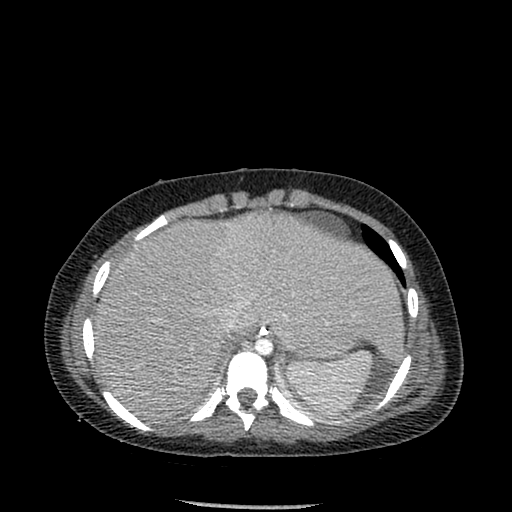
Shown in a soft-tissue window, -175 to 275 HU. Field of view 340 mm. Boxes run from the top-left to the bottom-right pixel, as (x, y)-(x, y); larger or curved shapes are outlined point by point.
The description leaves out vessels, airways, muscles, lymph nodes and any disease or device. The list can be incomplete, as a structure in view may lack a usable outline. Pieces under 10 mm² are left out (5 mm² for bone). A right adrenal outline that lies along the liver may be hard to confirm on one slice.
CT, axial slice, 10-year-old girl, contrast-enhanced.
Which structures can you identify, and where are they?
Liver: outline (266, 211) (282, 212) (327, 236) (352, 245) (386, 270) (395, 286) (401, 309) (404, 337) (401, 360) (397, 364) (392, 363) (370, 341) (354, 333) (339, 333) (305, 345) (287, 346) (278, 339) (270, 321) (256, 320) (247, 327) (230, 332) (223, 339) (205, 387) (183, 411) (164, 418) (144, 417) (131, 411) (108, 387) (95, 349) (96, 312) (118, 265) (141, 240) (174, 224) (192, 220) (226, 221); 172.3 cm²
Spinal canal: (237, 388)-(256, 405)
Esophagus: (253, 322)-(272, 337); 1.1 cm²
Spleen: outline (361, 350) (371, 353) (371, 371) (358, 397) (344, 411) (334, 414) (317, 411) (294, 390) (288, 381) (286, 370) (291, 364) (334, 361); 16.3 cm²
Heart: (301, 210)-(350, 236); 3.6 cm²
Stomach: (301, 336)-(353, 360); 3.8 cm²
Left lung: outline (363, 226) (370, 228) (385, 241) (401, 271) (400, 276) (367, 244) (363, 236); 2.9 cm²
Bones: (82, 319)-(94, 357); outline (106, 262) (109, 263) (109, 272) (103, 285) (95, 293) (93, 290) (93, 285) (96, 274) (101, 266); outline (105, 392) (109, 392) (148, 429) (140, 429) (117, 415) (106, 401) (104, 396); outline (161, 216) (163, 216) (166, 219) (167, 222) (165, 224) (158, 227) (142, 238) (136, 238) (136, 236) (142, 230); outline (243, 351) (249, 351) (257, 355) (265, 365) (265, 383) (268, 390) (264, 397) (267, 403) (260, 408) (255, 407) (253, 404) (258, 395) (251, 387) (244, 387) (237, 392) (238, 408) (253, 416) (253, 421) (247, 429) (244, 428) (240, 416) (227, 405) (226, 401) (229, 396) (226, 393) (216, 404) (209, 416) (200, 420) (193, 420) (192, 416) (204, 405) (216, 388) (226, 390) (230, 361) (235, 355); outline (271, 388) (276, 388) (280, 397) (290, 406) (298, 410) (301, 410) (305, 413) (308, 412) (306, 415) (311, 420) (311, 424) (306, 425) (299, 423) (282, 415) (279, 406) (272, 398) (270, 392); outline (408, 356) (410, 358) (410, 365) (403, 381) (395, 393) (384, 404) (377, 407) (386, 396) (388, 388) (402, 362); outline (390, 240) (395, 242) (403, 253) (406, 260) (406, 264) (404, 267) (401, 266) (396, 259) (390, 247); (407, 289)-(418, 316)
Skin surface: outline (248, 168) (311, 170) (359, 180) (395, 201) (424, 233) (439, 259) (451, 293) (463, 351) (463, 376) (457, 399) (446, 417) (433, 429) (397, 445) (343, 455) (190, 457) (150, 451) (112, 439) (77, 415) (64, 400) (46, 360) (44, 322) (54, 279) (86, 232) (118, 201) (151, 184)